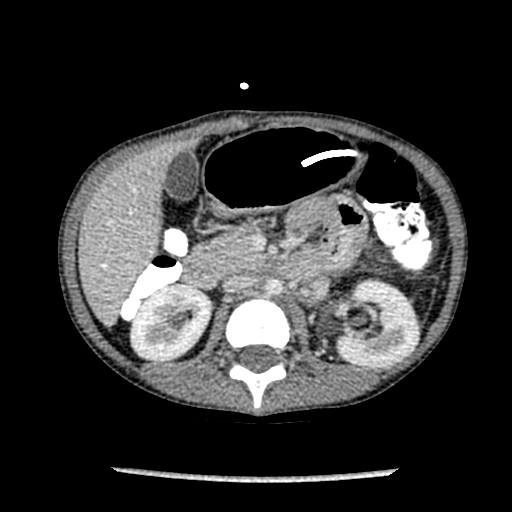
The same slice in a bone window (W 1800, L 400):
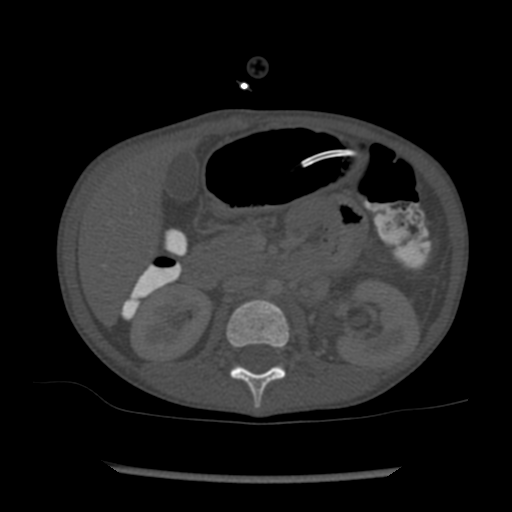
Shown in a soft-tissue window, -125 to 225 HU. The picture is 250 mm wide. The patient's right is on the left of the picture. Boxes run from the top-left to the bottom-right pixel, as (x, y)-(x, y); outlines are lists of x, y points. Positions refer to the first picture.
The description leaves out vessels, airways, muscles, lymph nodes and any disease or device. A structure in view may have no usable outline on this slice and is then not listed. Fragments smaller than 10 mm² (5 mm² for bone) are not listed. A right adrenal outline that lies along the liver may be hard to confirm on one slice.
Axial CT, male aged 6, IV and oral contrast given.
Structures:
| Label | Position |
|---|---|
| Spinal canal | outline (255, 344) (264, 344) (269, 346) (276, 353) (276, 360) (274, 364) (269, 369) (260, 373) (256, 373) (247, 369) (240, 359) (242, 350) (247, 346) |
| Liver | outline (186, 139) (191, 142) (180, 144) (163, 166) (154, 250) (131, 279) (114, 322) (110, 326) (105, 325) (88, 302) (78, 267) (78, 241) (88, 203) (100, 183) (126, 160) (156, 146) |
| Gallbladder | outline (181, 149) (188, 151) (194, 156) (197, 168) (197, 186) (194, 194) (188, 198) (182, 198) (173, 195) (167, 189) (165, 184) (165, 177) (168, 167) (174, 156) |
| Stomach | outline (273, 123) (306, 125) (352, 138) (360, 151) (355, 177) (339, 187) (281, 209) (217, 216) (203, 195) (200, 165) (204, 154) (213, 143) (226, 136) |
| Pancreas | outline (222, 234) (237, 234) (245, 236) (251, 245) (251, 249) (262, 256) (262, 261) (258, 265) (232, 264) (227, 263) (216, 257) (209, 251) (208, 245) (213, 239) |
| Duodenum | outline (193, 254) (208, 255) (220, 264) (242, 268) (246, 271) (246, 273) (232, 274) (214, 285) (201, 286) (188, 278) (185, 274) (186, 260) (189, 256); outline (321, 257) (349, 259) (351, 260) (351, 265) (344, 271) (315, 275) (298, 279) (287, 278) (275, 272) (275, 270) (282, 266) (297, 265) |
| Small intestine | outline (330, 195) (348, 196) (360, 205) (367, 220) (362, 248) (355, 255) (300, 258) (298, 253) (317, 242) (324, 233) (324, 227) (321, 223) (315, 222) (293, 232) (286, 222) (286, 215) (300, 204) |
| Large intestine | outline (170, 224) (177, 224) (188, 239) (187, 253) (181, 264) (180, 277) (146, 295) (135, 309) (131, 318) (125, 320) (120, 315) (122, 304) (143, 268) (154, 254) (163, 227); outline (360, 137) (377, 140) (401, 152) (417, 169) (431, 240) (431, 256) (419, 271) (407, 271) (397, 263) (378, 234) (367, 208) (350, 190) (361, 169) |
| Right kidney | outline (182, 284) (198, 289) (211, 303) (211, 315) (202, 334) (190, 348) (172, 359) (156, 361) (142, 357) (130, 342) (131, 327) (138, 310) (156, 291) |
| Left kidney | outline (367, 281) (381, 282) (399, 289) (413, 310) (419, 332) (417, 341) (407, 356) (382, 368) (365, 368) (350, 362) (342, 353) (339, 344) (344, 328) (362, 325) (368, 320) (368, 313) (353, 299) (355, 289) |
| Bones | outline (257, 299) (271, 302) (282, 311) (289, 328) (289, 336) (282, 348) (274, 347) (267, 343) (250, 343) (234, 347) (228, 340) (226, 327) (233, 312) (245, 302); outline (238, 365) (244, 367) (255, 374) (263, 373) (274, 366) (280, 366) (285, 371) (285, 375) (280, 379) (272, 380) (265, 386) (261, 395) (260, 405) (258, 407) (255, 407) (254, 397) (248, 385) (242, 379) (233, 378) (229, 373) (234, 367) |
| Skin surface | outline (220, 110) (317, 112) (359, 120) (424, 152) (451, 181) (467, 228) (467, 266) (457, 308) (435, 348) (410, 373) (378, 395) (337, 409) (267, 417) (188, 407) (153, 395) (121, 377) (88, 346) (74, 325) (60, 286) (57, 252) (62, 215) (79, 178) (101, 154) (125, 140) |